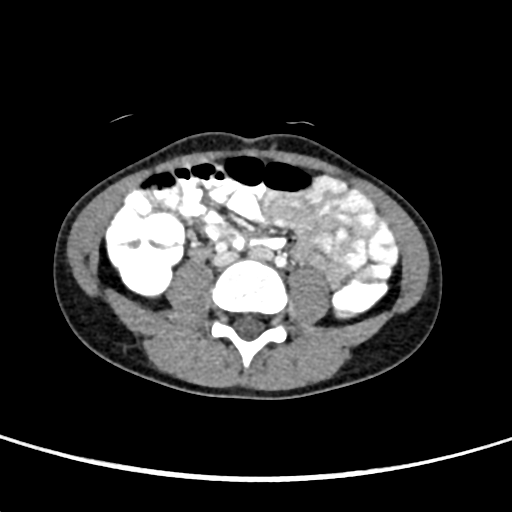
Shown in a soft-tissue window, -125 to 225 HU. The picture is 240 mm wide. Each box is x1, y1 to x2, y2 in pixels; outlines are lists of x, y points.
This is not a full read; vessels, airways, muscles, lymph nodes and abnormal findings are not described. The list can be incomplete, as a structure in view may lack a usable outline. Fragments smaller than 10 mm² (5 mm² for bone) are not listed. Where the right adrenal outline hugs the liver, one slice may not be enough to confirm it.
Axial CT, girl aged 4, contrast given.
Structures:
Small intestine: outline [200, 161, 219, 164, 225, 174, 241, 186, 258, 188, 262, 184, 276, 194, 302, 192, 315, 176, 351, 184, 374, 204, 389, 226, 397, 246, 396, 263, 370, 261, 334, 289, 313, 266, 300, 265, 287, 251, 274, 251, 266, 245, 239, 251, 226, 241, 218, 240, 213, 243, 208, 258, 202, 261, 191, 259, 187, 254, 189, 250, 207, 245, 193, 226, 186, 225, 166, 210, 144, 215, 125, 203, 124, 198, 155, 172]; 39.1 cm²
Large intestine: outline [122, 206, 132, 208, 143, 217, 153, 213, 168, 213, 183, 225, 183, 255, 170, 267, 171, 281, 158, 294, 143, 295, 127, 287, 109, 259, 106, 232]; x1=225 y1=156 x2=311 y2=192; x1=332 y1=263 x2=391 y2=319; 21.2 cm²
Bones: outline [216, 322, 230, 327, 242, 340, 247, 342, 253, 341, 265, 331, 279, 326, 283, 328, 286, 336, 285, 339, 281, 342, 271, 340, 265, 343, 252, 356, 249, 363, 246, 366, 243, 362, 239, 350, 227, 336, 215, 337, 212, 335, 212, 326]; outline [246, 260, 253, 260, 270, 268, 281, 280, 287, 301, 279, 311, 274, 313, 230, 311, 220, 307, 214, 301, 212, 291, 222, 274, 233, 264]
Skin surface: outline [214, 131, 244, 136, 275, 133, 305, 136, 377, 177, 415, 209, 437, 246, 441, 263, 441, 299, 428, 335, 412, 354, 383, 373, 345, 387, 288, 399, 241, 399, 197, 395, 150, 381, 103, 359, 77, 337, 58, 303, 53, 274, 55, 245, 68, 212, 87, 191, 122, 168, 181, 138]